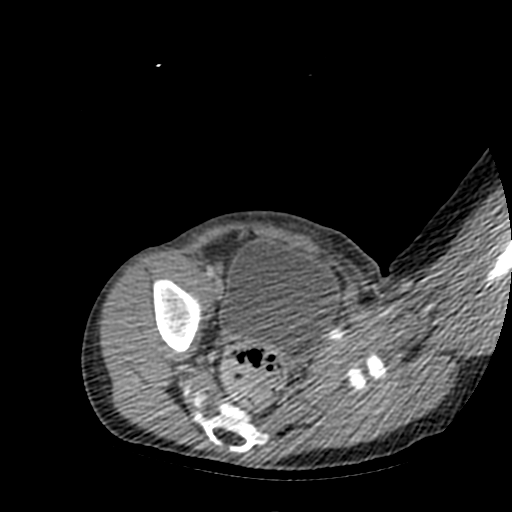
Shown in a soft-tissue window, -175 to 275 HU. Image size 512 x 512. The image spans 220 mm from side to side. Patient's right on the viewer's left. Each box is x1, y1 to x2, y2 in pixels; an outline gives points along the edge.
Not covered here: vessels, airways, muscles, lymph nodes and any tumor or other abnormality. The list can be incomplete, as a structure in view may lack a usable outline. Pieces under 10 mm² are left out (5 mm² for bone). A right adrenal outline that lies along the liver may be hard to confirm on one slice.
CT, axial slice, boy, younger than 2 years, IV and oral contrast given.
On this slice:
Urinary bladder at outline [258, 238, 270, 238, 313, 256, 325, 264, 339, 282, 337, 310, 316, 348, 302, 359, 291, 356, 265, 339, 250, 338, 226, 343, 221, 336, 220, 316, 231, 261, 243, 243]. Rectum at outline [251, 340, 266, 342, 280, 350, 289, 368, 288, 382, 282, 394, 269, 407, 258, 411, 235, 405, 223, 389, 220, 373, 225, 351, 230, 346]. Left femoral head: x1=345 y1=352 x2=388 y2=393. Other bones: x1=154 y1=280 x2=200 y2=351; outline [222, 404, 228, 404, 242, 411, 248, 418, 247, 423, 250, 424, 260, 434, 267, 436, 265, 441, 263, 443, 255, 443, 245, 451, 231, 450, 231, 446, 242, 446, 246, 443, 247, 440, 237, 431, 228, 429, 223, 425, 218, 425, 212, 428, 211, 431, 219, 443, 217, 444, 212, 441, 201, 423, 194, 418, 196, 413, 199, 413, 205, 421, 220, 416, 222, 413, 220, 406]; x1=488 y1=241 x2=511 y2=279. The outer skin contour is at outline [485, 155, 493, 163, 505, 202, 511, 240, 510, 299, 479, 379, 443, 428, 393, 453, 360, 461, 332, 465, 319, 463, 309, 468, 266, 469, 187, 455, 147, 441, 125, 439, 108, 428, 100, 418, 84, 380, 86, 327, 100, 293, 117, 270, 132, 257, 170, 242, 214, 218, 244, 212, 277, 212, 341, 233, 377, 265, 383, 276, 387, 276, 392, 272, 396, 258].